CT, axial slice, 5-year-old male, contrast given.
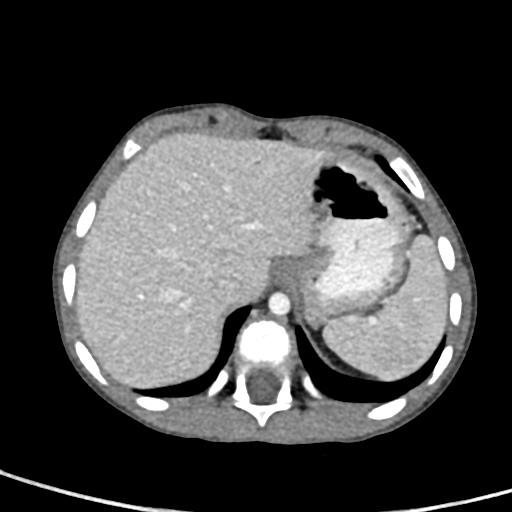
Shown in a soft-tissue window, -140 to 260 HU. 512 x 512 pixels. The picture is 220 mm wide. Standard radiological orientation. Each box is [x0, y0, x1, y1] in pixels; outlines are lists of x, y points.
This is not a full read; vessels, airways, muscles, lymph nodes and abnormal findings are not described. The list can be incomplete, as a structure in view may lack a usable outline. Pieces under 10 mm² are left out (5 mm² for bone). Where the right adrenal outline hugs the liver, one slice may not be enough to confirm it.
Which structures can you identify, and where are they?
Liver at outline 182,133 242,141 282,142 328,151 332,155 309,180 308,239 303,252 295,256 272,257 261,293 251,301 244,303 244,286 239,280 221,276 214,282 211,294 223,314 212,362 199,374 183,381 135,387 118,380 106,370 82,331 77,307 82,250 102,200 121,171 154,142. Right lung: outline 242,308 246,308 248,309 248,311 235,332 233,342 231,344 231,349 227,358 219,368 211,382 202,389 186,395 157,394 156,391 173,388 175,386 193,382 207,374 212,369 222,351 226,321 237,310. Vertebral canal: [249, 371, 277, 400]. The esophagus is at [276, 263, 300, 285]. Left lung at outline 298,328 303,332 316,355 330,369 361,380 386,383 402,380 418,371 436,351 438,350 439,353 429,373 420,382 400,395 385,401 346,401 324,393 313,382 298,349; [378, 158, 397, 179]. Stomach at outline 344,159 369,166 389,184 409,218 410,237 399,279 391,291 364,308 310,323 304,316 301,296 302,273 312,256 309,243 310,183 324,164. The spleen is at outline 419,235 431,240 441,261 447,304 445,324 438,344 422,365 398,379 383,380 346,363 326,344 322,331 335,318 372,316 379,312 405,282 410,270 410,249. Bone: [63, 264, 75, 303]; outline 77,342 80,342 87,349 97,365 101,376 105,380 105,383 99,381 82,363 76,352 75,345; [76, 202, 95, 236]; [124, 140, 140, 158]; [137, 397, 168, 410]; [209, 371, 227, 395]; outline 246,366 247,368 243,374 245,388 249,398 249,402 253,405 263,406 274,404 277,401 278,394 286,376 289,381 289,394 291,397 289,407 283,410 274,411 268,416 263,425 260,425 255,416 248,411 238,407 235,404 237,401 233,395 237,388 237,379 242,371 242,368; [240, 320, 289, 365]; [304, 377, 317, 395]; [368, 398, 405, 419]; outline 397,158 401,158 415,174 423,191 422,198 416,196 411,191 390,165 390,163; [428, 346, 452, 383]; [438, 237, 454, 269]; [450, 293, 461, 324]. Body surface (skin): outline 195,103 223,103 274,117 329,115 353,120 391,138 429,180 453,218 467,249 476,285 476,317 469,345 456,372 442,392 415,417 391,431 352,443 289,446 207,442 162,433 136,421 104,400 77,372 64,348 53,300 53,262 62,230 97,170 133,125 159,110.